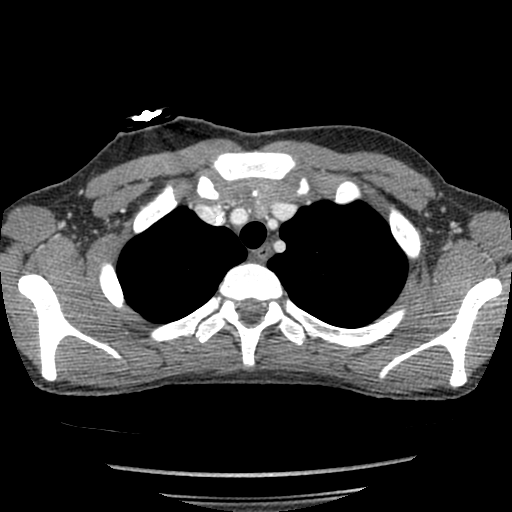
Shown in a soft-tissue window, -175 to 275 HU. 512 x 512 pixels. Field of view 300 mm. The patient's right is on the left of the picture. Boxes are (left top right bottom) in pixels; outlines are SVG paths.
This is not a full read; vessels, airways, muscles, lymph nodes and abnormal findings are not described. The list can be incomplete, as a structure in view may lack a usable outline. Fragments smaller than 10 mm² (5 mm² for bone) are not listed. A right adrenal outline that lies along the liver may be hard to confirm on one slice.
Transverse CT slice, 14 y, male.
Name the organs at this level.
Spinal canal, right lung, left lung and esophagus.
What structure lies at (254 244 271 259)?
Esophagus.
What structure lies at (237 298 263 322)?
Spinal canal.
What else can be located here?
Right lung: outline M182 207L210 226H223L230 230L239 238L246 254L242 261L225 272L204 303L178 319L159 323L146 318L126 300L118 278V260L133 238Z; about 33.1 cm² on this slice
Left lung: outline M317 202H331L338 206L362 202L382 218L405 257V280L396 297L363 325H333L299 307L268 266L271 258L286 250V243L280 236L282 225L301 208Z; about 43.3 cm² on this slice
Skeleton: outline M30 274L41 276L51 286L60 305V310L71 326L80 333L112 348L119 357H114L104 349L75 335H66L59 341L55 349V378L50 380L44 377L40 358L38 317L33 309V303L18 289L20 278Z; (100 265 122 307); outline M169 186L173 190V196L176 202L174 207L146 228L137 232L133 227L136 216L144 208L152 203Z; outline M213 298L219 299L217 307L204 316L197 323L193 333L182 334L168 340H158L153 336V333L158 328L184 318Z; outline M226 300L233 303L238 321L249 329L263 321L272 301L280 307L286 317L300 326L302 324L286 310L287 301L336 328L352 330L363 328L400 310L402 316L388 333L359 346H345L319 335H311L303 326L301 327L304 337L302 342L297 344L280 328L282 322L280 318L261 330L253 351V364L249 365L243 362L238 330L225 317L221 318L224 324L204 342L196 336L198 327L217 314Z; (197 176 217 198); (214 152 294 180); (220 264 281 300); (298 178 308 193); (336 182 359 203); outline M486 278L497 279L502 288L495 299L492 298L484 302L477 310L465 346L464 371L466 380L461 385L454 386L450 383L453 359L447 348L441 344L431 345L413 353L389 369L382 377L380 376L384 367L394 358L418 348L446 332L456 320L457 310L460 308L468 290Z; outline M393 211L401 215L417 232L420 242V248L416 255H410L407 253L392 233L390 227V216Z
Outer skin contour: outline M183 117L244 131L319 125L372 128L412 147L452 184L489 198L504 208L510 215L511 229L510 300L491 355L476 384L459 397L433 401L387 399L334 387L296 384L167 385L104 396L61 395L39 387L20 355L1 300L2 214L23 196L76 172L128 128L143 129Z